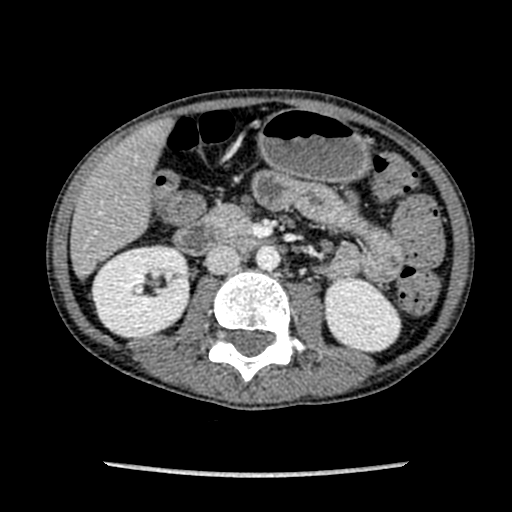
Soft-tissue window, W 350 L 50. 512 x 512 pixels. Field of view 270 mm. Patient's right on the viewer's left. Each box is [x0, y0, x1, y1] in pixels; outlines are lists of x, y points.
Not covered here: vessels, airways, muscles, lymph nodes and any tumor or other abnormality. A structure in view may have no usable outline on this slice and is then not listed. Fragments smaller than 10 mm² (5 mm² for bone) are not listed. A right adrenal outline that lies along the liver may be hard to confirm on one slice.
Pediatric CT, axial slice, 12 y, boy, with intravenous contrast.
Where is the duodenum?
At [173, 222, 215, 256]; outline 233,238 273,238 283,242 287,246 288,250 286,253 282,253 272,243 261,243 253,249 249,258 246,261 244,261 241,258 237,248 228,242 229,239.
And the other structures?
Liver: outline 165,117 173,120 173,126 151,175 146,228 101,261 86,277 78,277 72,264 70,232 76,203 84,185 98,164 120,142 145,125
Right kidney: outline 152,245 171,248 185,260 187,303 179,317 161,331 139,338 118,335 109,330 98,316 92,298 93,280 101,267 114,256
Large intestine: [152, 170, 205, 226]; [167, 112, 233, 151]; outline 380,151 395,153 406,160 418,177 415,189 430,196 439,210 444,256 434,267 440,282 436,301 424,314 409,313 399,302 397,279 404,258 392,229 392,217 398,202 390,199 381,203 371,182 372,159
Pancreas: [206, 203, 252, 238]
Small intestine: outline 262,170 318,182 334,190 354,190 359,208 391,235 400,251 401,265 396,275 381,284 369,280 361,272 332,280 319,275 316,267 333,255 340,241 354,245 363,241 347,229 309,218 296,209 279,211 258,204 250,185 254,174
Stomach: outline 285,109 326,113 351,125 369,149 365,173 352,180 328,181 272,168 260,155 258,134 269,116
Left kidney: outline 345,278 356,278 370,283 396,310 400,321 399,334 385,349 368,352 345,345 338,341 330,330 325,314 325,294 334,282
Bones: outline 247,272 267,276 279,285 289,308 287,335 291,341 297,340 303,347 298,349 293,344 286,364 269,363 246,381 231,364 212,361 209,352 218,342 230,343 240,354 249,358 259,355 276,341 275,332 257,327 227,328 216,318 214,305 219,290 234,276
Skin surface: outline 239,88 315,91 370,108 404,128 432,151 463,195 473,228 474,263 471,286 461,316 448,339 432,357 382,391 343,402 267,411 243,411 207,403 140,381 106,364 74,338 56,309 46,270 47,231 58,194 77,163 113,130 153,108 196,94